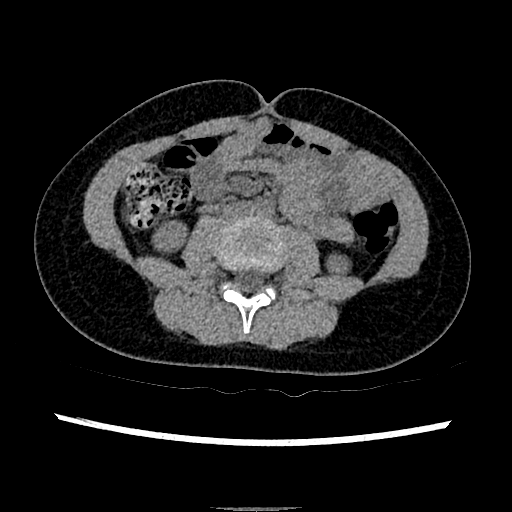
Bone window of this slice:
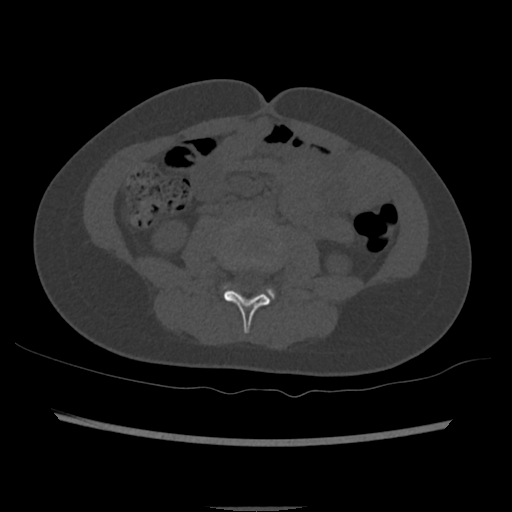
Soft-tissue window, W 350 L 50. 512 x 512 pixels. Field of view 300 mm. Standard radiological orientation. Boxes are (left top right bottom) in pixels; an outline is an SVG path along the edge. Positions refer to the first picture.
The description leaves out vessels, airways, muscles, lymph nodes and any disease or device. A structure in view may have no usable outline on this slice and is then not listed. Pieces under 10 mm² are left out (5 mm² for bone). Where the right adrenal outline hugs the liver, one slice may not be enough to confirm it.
Pediatric CT, axial slice, 9 y, female.
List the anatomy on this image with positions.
[{"structure": "small intestine", "location": ["outline M263 116L283 121L300 136L360 158L383 181L389 199L353 214H341L351 225L353 241L343 243L327 239L291 222L278 207L279 193L275 186L266 185L253 195L229 193L218 200H199L189 175L172 171L162 163L163 155L179 140L204 136L224 138L243 123Z"]},
{"structure": "large intestine", "location": ["outline M142 162L156 165L164 174L186 176L192 184V194L189 206L184 211L180 213L164 212L148 227L132 229L125 223L122 215L123 183L130 170Z", "(353 202 399 254)"]},
{"structure": "right kidney", "location": ["(151 219 188 253)"]},
{"structure": "left kidney", "location": ["(326 251 351 276)"]},
{"structure": "bones", "location": ["outline M229 289L237 292L247 300L261 293L265 294L270 299V302L267 305H261L255 310L251 318L248 331L246 333L244 332L243 319L238 306L231 301H227L223 297L224 292Z"]},
{"structure": "skin surface", "location": ["outline M205 80L242 82L265 96L295 88H314L343 96L386 119L422 154L457 207L467 233L471 258L463 303L450 326L434 343L393 367L359 375H303L229 367H189L141 361L110 351L85 337L60 314L42 285L34 254L36 217L49 185L93 137L120 116L162 92Z"]}]